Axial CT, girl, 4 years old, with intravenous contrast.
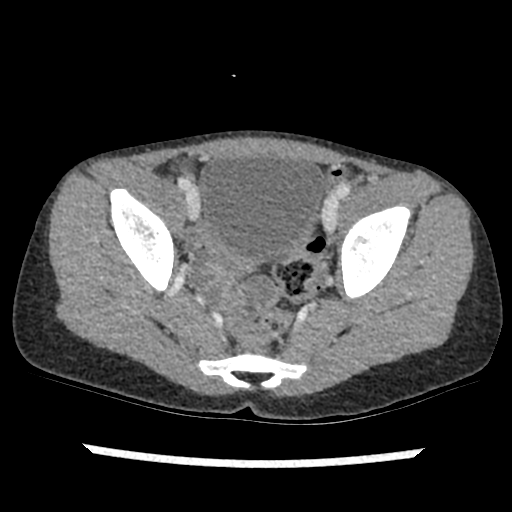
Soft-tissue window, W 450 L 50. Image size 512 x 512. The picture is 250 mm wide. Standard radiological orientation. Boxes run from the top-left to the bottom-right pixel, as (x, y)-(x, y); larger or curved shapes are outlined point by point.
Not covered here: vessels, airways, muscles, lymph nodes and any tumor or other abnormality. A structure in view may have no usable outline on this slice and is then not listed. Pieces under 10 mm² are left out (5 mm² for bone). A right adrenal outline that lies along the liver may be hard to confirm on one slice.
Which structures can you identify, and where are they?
| Structure | Location |
|---|---|
| Small intestine | outline (177, 156) (188, 156) (195, 160) (196, 175) (193, 179) (176, 177) (167, 170) (166, 166) (168, 162) (172, 158); outline (200, 217) (212, 237) (228, 253) (242, 260) (259, 262) (262, 273) (271, 279) (280, 297) (255, 319) (227, 330) (224, 317) (189, 284) (193, 253) (184, 242) (183, 232) (187, 225) (194, 224); 14.6 cm² |
| Large intestine | outline (276, 306) (279, 306) (284, 310) (294, 311) (295, 317) (282, 336) (274, 341) (269, 329) (259, 319) (262, 315); outline (314, 225) (321, 226) (329, 239) (331, 262) (322, 289) (305, 303) (294, 306) (287, 300) (274, 281) (270, 269) (272, 264) (296, 246); (326, 163)-(349, 183); 10.3 cm² |
| Urinary bladder | outline (238, 154) (296, 157) (314, 163) (323, 175) (321, 200) (309, 226) (292, 246) (274, 256) (263, 259) (239, 257) (216, 239) (206, 222) (200, 183) (202, 168) (219, 156); 25.2 cm² |
| Rectum | outline (254, 321) (261, 323) (265, 327) (270, 335) (272, 344) (261, 349) (249, 351) (243, 350) (234, 341) (232, 331) (238, 326); 2.2 cm² |
| Bones | outline (120, 188) (126, 190) (156, 215) (169, 232) (174, 257) (171, 275) (164, 290) (156, 289) (143, 277) (118, 239) (111, 216) (110, 193); outline (244, 354) (260, 355) (293, 365) (304, 365) (306, 369) (298, 378) (285, 377) (274, 387) (265, 387) (262, 385) (262, 382) (270, 379) (275, 374) (271, 371) (232, 370) (230, 373) (234, 377) (249, 385) (247, 387) (237, 387) (224, 381) (220, 375) (205, 374) (198, 365) (201, 360) (215, 361); outline (395, 206) (403, 206) (410, 213) (396, 257) (379, 283) (364, 294) (352, 298) (345, 292) (341, 269) (341, 248) (345, 237) (362, 218) |
| Skin surface | outline (226, 130) (275, 130) (315, 136) (422, 166) (450, 183) (467, 200) (483, 226) (499, 284) (499, 331) (482, 367) (460, 381) (373, 411) (288, 422) (249, 413) (171, 409) (64, 379) (34, 366) (21, 352) (14, 335) (13, 302) (36, 220) (59, 180) (78, 163) (103, 152) |